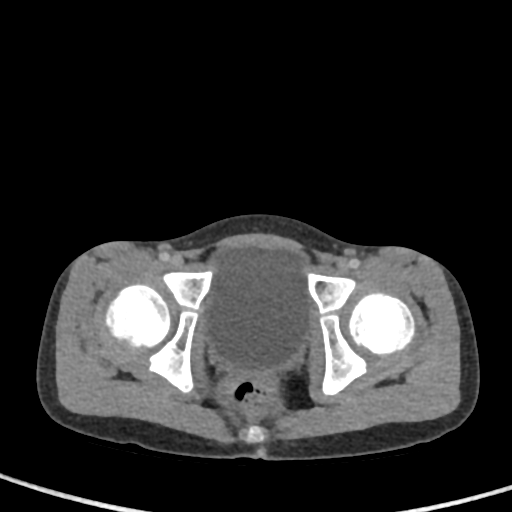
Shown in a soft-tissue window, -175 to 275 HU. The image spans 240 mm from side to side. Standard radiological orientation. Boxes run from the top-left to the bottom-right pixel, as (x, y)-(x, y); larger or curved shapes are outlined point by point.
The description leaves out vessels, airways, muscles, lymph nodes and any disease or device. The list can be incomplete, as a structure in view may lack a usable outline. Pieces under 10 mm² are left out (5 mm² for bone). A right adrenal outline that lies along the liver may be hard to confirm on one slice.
Pediatric CT, axial slice, 7 y, male, with contrast.
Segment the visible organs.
[{"structure": "urinary bladder", "location": ["outline (240, 245) (292, 248) (307, 257) (306, 281) (311, 311) (309, 333) (291, 362) (268, 372) (245, 372) (225, 365) (213, 354) (206, 338) (205, 320) (213, 281) (213, 255) (221, 248)"]},
{"structure": "rectum", "location": ["outline (248, 374) (272, 375) (275, 378) (275, 396) (273, 401) (268, 410) (257, 419) (248, 419) (245, 417) (224, 395) (221, 388) (226, 379) (233, 376)"]},
{"structure": "right femoral head", "location": ["outline (129, 285) (147, 286) (153, 289) (165, 302) (169, 315) (169, 325) (165, 336) (156, 345) (151, 347) (134, 346) (127, 340) (116, 337) (109, 330) (106, 322) (108, 306) (119, 292)"]},
{"structure": "left femoral head", "location": ["outline (373, 293) (384, 293) (398, 298) (411, 312) (414, 324) (413, 335) (407, 344) (399, 350) (376, 353) (358, 345) (351, 335) (349, 320) (354, 307) (364, 296)"]},
{"structure": "other bones", "location": ["outline (184, 311) (195, 312) (197, 314) (191, 339) (189, 360) (192, 387) (186, 392) (149, 368) (151, 363) (150, 358) (176, 334) (180, 315)", "outline (207, 271) (211, 272) (209, 287) (196, 309) (181, 305) (163, 279) (166, 274) (172, 272) (198, 273)", "(239, 426)-(263, 442)", "outline (311, 273) (331, 277) (347, 278) (352, 280) (355, 285) (344, 303) (339, 308) (321, 313) (317, 303) (309, 291) (308, 275)", "outline (329, 315) (337, 316) (342, 337) (352, 351) (365, 362) (366, 369) (364, 373) (354, 378) (334, 394) (326, 394) (322, 389) (326, 360) (320, 319) (323, 316)"]},
{"structure": "skin surface", "location": ["outline (248, 214) (292, 218) (353, 243) (408, 248) (445, 267) (465, 296) (477, 344) (479, 385) (475, 403) (467, 417) (448, 433) (418, 445) (368, 455) (298, 461) (174, 455) (97, 439) (73, 431) (52, 418) (38, 393) (37, 357) (52, 291) (68, 265) (84, 252) (107, 242) (172, 238) (225, 218)"]}]